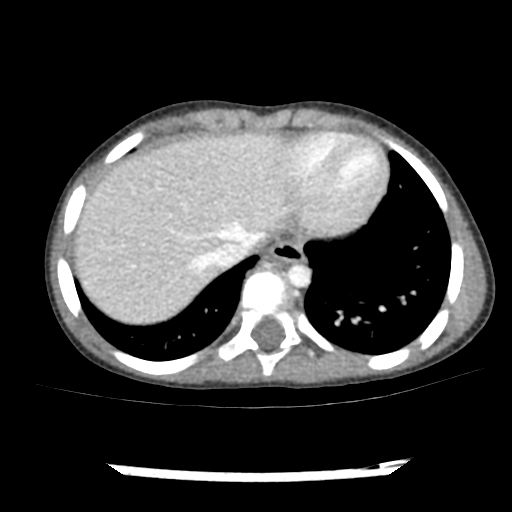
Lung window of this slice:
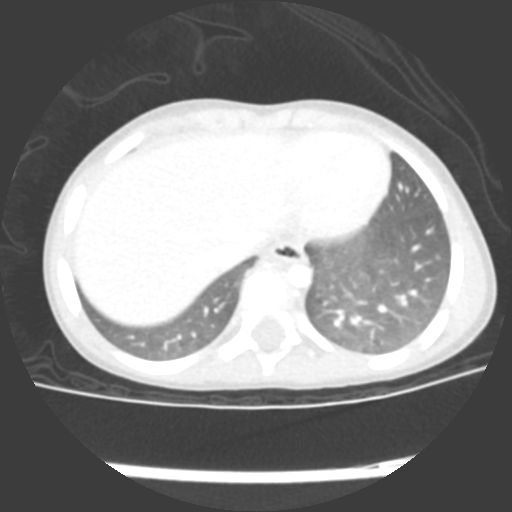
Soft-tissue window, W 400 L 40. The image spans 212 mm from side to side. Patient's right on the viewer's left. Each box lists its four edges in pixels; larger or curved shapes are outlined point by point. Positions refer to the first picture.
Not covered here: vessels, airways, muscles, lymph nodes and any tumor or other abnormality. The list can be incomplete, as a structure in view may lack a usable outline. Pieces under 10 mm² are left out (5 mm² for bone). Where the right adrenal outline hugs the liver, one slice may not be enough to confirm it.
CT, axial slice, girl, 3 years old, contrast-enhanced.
On this slice:
[{"structure": "liver", "location": ["outline (278, 130) (294, 132) (286, 156) (289, 181) (296, 195) (295, 228) (292, 231) (275, 233) (254, 247) (204, 284) (179, 310) (162, 319) (146, 323) (122, 321) (102, 311) (90, 299) (76, 271) (74, 239) (88, 197) (110, 171) (136, 156) (183, 138) (228, 131)"], "area": "about 51.6 cm² on this slice"},
{"structure": "right lung", "location": ["outline (252, 257) (255, 258) (254, 263) (243, 274) (237, 304) (223, 330) (208, 344) (181, 357) (145, 359) (120, 349) (96, 329) (83, 307) (82, 295) (100, 313) (117, 323) (136, 327) (158, 325) (176, 317) (215, 279)"], "area": "about 10.6 cm² on this slice"},
{"structure": "spinal canal", "location": ["left=250, top=316, right=285, bottom=349"]},
{"structure": "esophagus", "location": ["left=269, top=242, right=303, bottom=263"]},
{"structure": "heart", "location": ["outline (308, 129) (340, 130) (369, 137) (385, 156) (387, 178) (381, 196) (366, 219) (346, 233) (315, 237) (298, 228) (299, 195) (292, 182) (288, 159) (296, 139)"], "area": "about 14.8 cm² on this slice"},
{"structure": "left lung", "location": ["outline (391, 152) (398, 154) (421, 179) (441, 213) (449, 239) (449, 273) (439, 306) (426, 325) (398, 347) (374, 353) (364, 351) (361, 344) (347, 347) (329, 339) (310, 320) (306, 312) (306, 295) (314, 280) (314, 266) (307, 248) (344, 246) (368, 227) (388, 195) (392, 177) with a hole (344, 288) (356, 299) (364, 299) (367, 303) (355, 306) (343, 294) with a hole (409, 289) (416, 289) (418, 297) (409, 296) (408, 306) (403, 308) (393, 296) with a hole (378, 303) (384, 303) (402, 315) (402, 321) (388, 312) (379, 313) (375, 309) with a hole (338, 307) (346, 310) (340, 331) (331, 324) (335, 315) (324, 311) with a hole (354, 311) (384, 328) (376, 330) (372, 346) (368, 343) (369, 328) (359, 330) (347, 320)"], "area": "about 27.6 cm² on this slice"},
{"structure": "skeleton", "location": ["outline (60, 260) (63, 260) (67, 264) (71, 272) (75, 291) (79, 301) (79, 309) (76, 314) (74, 314) (67, 306) (60, 289) (58, 280) (58, 263)", "outline (80, 186) (82, 186) (85, 190) (83, 204) (75, 225) (70, 231) (66, 232) (64, 230) (64, 217) (66, 207) (73, 192)", "left=106, top=133, right=141, bottom=162", "outline (118, 352) (151, 362) (166, 362) (189, 356) (195, 356) (195, 359) (191, 364) (174, 373) (152, 374) (140, 371) (123, 363) (116, 356) (116, 353)", "outline (261, 272) (270, 272) (278, 276) (283, 282) (284, 296) (275, 312) (284, 312) (292, 319) (299, 338) (299, 341) (292, 344) (273, 365) (268, 375) (264, 373) (258, 357) (280, 352) (282, 350) (281, 343) (286, 337) (282, 323) (273, 313) (264, 314) (251, 329) (249, 335) (257, 345) (255, 349) (245, 349) (230, 359) (223, 359) (219, 353) (220, 349) (241, 328) (242, 313) (247, 309) (242, 304) (246, 282) (251, 276)", "outline (300, 315) (303, 315) (313, 329) (331, 346) (332, 348) (330, 350) (321, 347) (298, 327) (297, 322) (298, 317)", "left=369, top=350, right=408, bottom=369", "outline (390, 142) (396, 144) (415, 156) (429, 170) (439, 184) (444, 194) (446, 202) (445, 209) (443, 209) (440, 206) (431, 190) (416, 170) (398, 151) (392, 147)", "left=420, top=310, right=447, bottom=348", "left=448, top=244, right=463, bottom=302"]},
{"structure": "outer skin contour", "location": ["outline (195, 100) (258, 105) (336, 102) (371, 112) (421, 144) (453, 181) (489, 255) (494, 298) (489, 315) (476, 335) (449, 357) (416, 372) (391, 379) (314, 389) (178, 389) (121, 375) (83, 354) (60, 325) (45, 280) (45, 245) (58, 200) (78, 167) (113, 134) (158, 108)"]}]